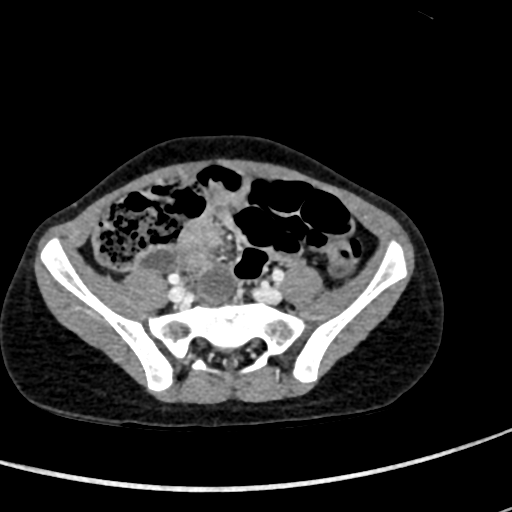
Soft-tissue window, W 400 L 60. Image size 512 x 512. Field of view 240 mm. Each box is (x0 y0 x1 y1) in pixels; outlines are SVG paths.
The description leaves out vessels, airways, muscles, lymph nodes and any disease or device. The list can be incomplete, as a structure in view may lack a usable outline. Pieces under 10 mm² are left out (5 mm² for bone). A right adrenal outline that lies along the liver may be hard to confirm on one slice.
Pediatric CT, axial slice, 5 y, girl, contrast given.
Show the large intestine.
Outline M180 176H192L199 182L205 188L208 204L201 216L182 226L177 243L144 253L129 271H115L99 264L91 235L101 209L122 194Z; outline M310 229L317 230L332 238H358L361 243L362 250L357 267L351 275L334 278L328 273V255L326 253L312 251L305 242L306 234Z.
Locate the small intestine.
Outline M209 163L248 174L292 178L317 185L336 195L347 206L355 220L354 229L347 235L336 236L309 227L304 233V265L289 266L274 259L260 278L241 279L225 302L215 307L206 305L196 297L180 273H153L143 269L140 262L150 252L176 247L184 227L206 214L211 202L210 194L194 174Z with a hole M215 215L243 244L242 255L232 266H223L214 257L213 246L220 237V230L212 222Z.
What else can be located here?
Bones: outline M53 239L59 242L76 274L94 296L116 314L141 325L171 367V382L166 388L159 391L151 389L140 360L126 341L100 313L52 275L43 262L41 253L47 243Z; outline M258 301L297 318L303 328L284 350L270 354L265 363L254 370L249 371L247 368L268 348L261 337H253L235 347H223L202 336H195L189 341L185 354L178 357L150 330L149 322L152 318L198 306L219 308L254 304Z; (194 360 205 369); outline M392 242L398 244L402 250L405 275L384 288L336 334L326 348L319 363L317 375L312 381L298 379L294 374L296 361L312 334L321 325L347 309L360 296L378 271Z
Skin surface: outline M218 134L258 136L289 146L386 199L408 216L427 246L443 300L441 339L427 370L391 405L357 417L153 430L80 421L55 415L32 404L1 367L0 309L1 295L33 233L46 219L143 150L173 138Z